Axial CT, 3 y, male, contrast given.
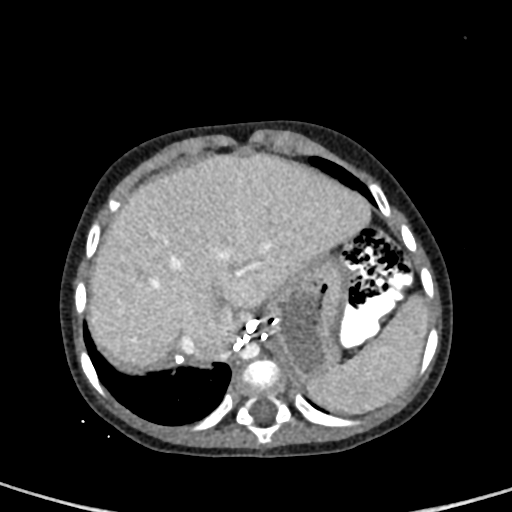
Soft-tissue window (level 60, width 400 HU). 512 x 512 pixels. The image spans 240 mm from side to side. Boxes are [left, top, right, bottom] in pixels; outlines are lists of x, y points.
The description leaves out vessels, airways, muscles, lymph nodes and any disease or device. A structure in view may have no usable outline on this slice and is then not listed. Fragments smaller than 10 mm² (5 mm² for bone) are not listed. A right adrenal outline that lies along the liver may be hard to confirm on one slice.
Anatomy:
| Label | Position |
|---|---|
| Right lung | outline 86,333 107,363 126,376 141,377 159,372 173,376 179,368 209,372 216,364 225,364 230,372 229,381 220,401 203,417 179,425 150,421 122,404 101,381 88,352 |
| Liver | outline 255,154 301,164 336,181 366,202 369,217 332,246 297,267 269,298 251,307 233,310 237,334 221,359 208,361 200,357 189,334 183,335 163,357 146,366 126,365 113,359 103,350 92,329 90,292 100,250 116,217 138,190 155,180 214,156 246,158 |
| Spinal canal | [252, 400, 276, 424] |
| Stomach | outline 324,254 337,261 343,277 343,292 334,323 334,340 341,351 341,358 325,371 302,380 277,335 264,324 264,318 275,310 273,298 288,279 307,262 |
| Left lung | outline 313,156 330,160 351,172 365,184 372,196 373,203 357,192 342,185 336,180 313,167 308,162 308,159 |
| Spleen | outline 417,294 425,298 427,321 419,366 409,387 388,403 360,414 339,414 315,402 308,393 309,383 360,352 403,304 |
| Large intestine | outline 371,224 377,225 405,250 413,265 413,282 411,287 403,290 403,300 381,318 380,329 375,335 361,345 343,349 335,333 345,288 338,253 349,235 |
| Skeleton | [75, 283, 86, 312]; [81, 353, 102, 393]; [87, 225, 99, 256]; outline 227,395 229,395 231,398 231,407 221,418 212,426 204,429 195,429 221,405; outline 251,399 254,399 248,406 247,412 252,418 250,425 253,427 264,429 270,428 277,423 276,416 279,408 273,399 283,404 289,412 289,419 279,424 278,427 270,435 269,441 261,442 257,435 246,424 239,423 236,418 240,409 245,407; [244, 360, 277, 387]; outline 298,394 310,406 323,414 339,418 342,420 347,420 352,423 349,425 330,426 311,421 303,414 296,405 296,396; [370, 185, 389, 215]; [401, 225, 415, 250]; [421, 268, 433, 296]; [422, 330, 437, 371] |
| Outer skin contour | outline 265,120 307,122 343,134 376,158 405,191 430,230 449,278 453,320 447,363 434,391 413,416 391,431 344,451 275,458 193,457 156,451 131,439 103,419 86,401 74,380 64,348 59,312 60,285 68,249 95,186 107,169 129,150 162,134 185,128 |